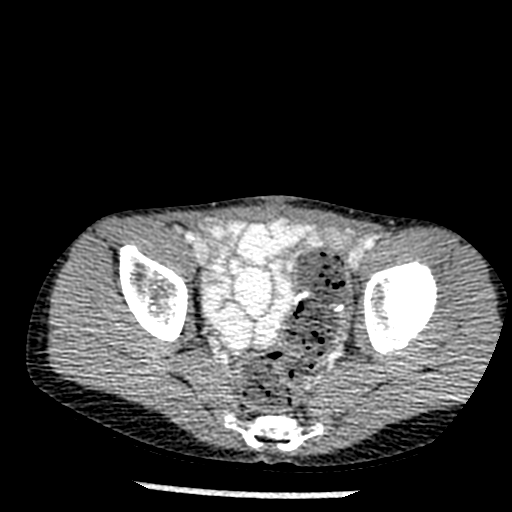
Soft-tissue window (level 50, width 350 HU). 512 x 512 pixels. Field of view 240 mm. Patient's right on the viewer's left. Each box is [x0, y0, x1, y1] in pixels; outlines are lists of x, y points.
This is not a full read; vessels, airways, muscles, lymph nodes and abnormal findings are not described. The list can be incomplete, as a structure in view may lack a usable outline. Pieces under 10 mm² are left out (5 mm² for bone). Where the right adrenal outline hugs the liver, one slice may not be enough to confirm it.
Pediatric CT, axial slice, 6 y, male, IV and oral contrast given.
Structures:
| Structure | Location |
|---|---|
| Small intestine | outline 206,214 254,221 269,221 285,215 309,225 348,226 354,239 346,251 319,244 296,251 290,260 292,298 279,322 273,343 253,345 233,353 225,349 219,338 207,328 200,304 199,281 211,248 196,221 |
| Large intestine | outline 312,247 336,252 349,269 353,287 353,314 348,334 337,351 315,372 298,355 276,344 278,332 296,299 293,258 |
| Rectum | outline 266,349 278,349 293,355 308,370 300,402 293,409 278,413 255,411 245,406 236,394 234,376 239,362 251,352 |
| Bones | outline 125,245 135,246 141,254 170,269 182,279 187,290 187,307 183,325 174,340 161,340 152,335 130,310 122,291 119,269 120,249; outline 229,414 238,419 253,423 263,416 284,416 294,420 296,426 299,428 304,429 320,424 323,429 320,434 306,438 292,450 282,450 277,446 278,444 287,444 290,441 288,438 275,438 255,434 253,437 262,444 255,448 246,442 239,431 225,426 226,422 224,417; outline 415,261 426,266 434,280 434,309 426,327 411,338 407,345 381,353 372,345 365,325 364,295 367,283 377,272 |
| Skin surface | outline 264,195 299,196 433,222 464,238 496,272 505,289 507,304 491,355 462,406 424,445 383,459 333,467 201,459 141,443 95,423 51,398 33,379 26,359 26,338 34,302 57,258 88,226 104,216 125,210 |